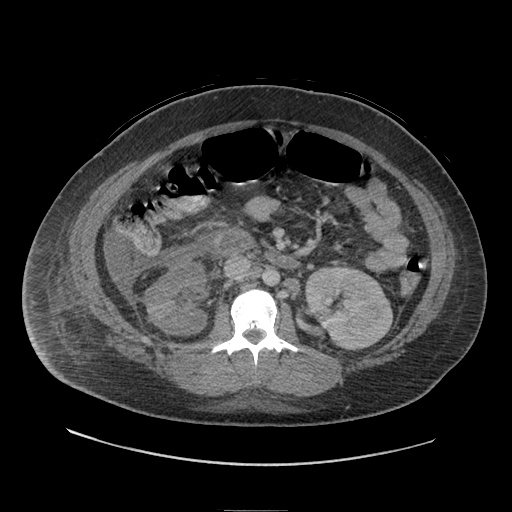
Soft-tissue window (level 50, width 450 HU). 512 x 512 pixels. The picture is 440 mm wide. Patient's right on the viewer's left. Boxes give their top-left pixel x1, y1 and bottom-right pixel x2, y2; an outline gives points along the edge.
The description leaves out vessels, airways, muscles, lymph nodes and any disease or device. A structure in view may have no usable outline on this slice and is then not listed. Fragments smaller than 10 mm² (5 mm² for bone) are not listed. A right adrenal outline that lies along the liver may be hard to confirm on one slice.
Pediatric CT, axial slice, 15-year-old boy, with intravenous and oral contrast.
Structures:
The vertebral canal is at x1=245 y1=328 x2=262 y2=341. The duodenum is at x1=214 y1=227 x2=254 y2=254; outline [268, 248, 273, 248, 279, 253, 297, 261, 300, 264, 299, 266, 293, 270, 287, 270, 272, 264, 264, 256, 264, 252]. Small bowel: x1=245 y1=195 x2=281 y2=222; outline [373, 177, 382, 180, 388, 197, 397, 205, 401, 217, 398, 229, 410, 244, 405, 261, 399, 267, 380, 273, 369, 270, 365, 265, 368, 255, 378, 249, 380, 244, 367, 234, 357, 211, 340, 207, 334, 203, 348, 186, 365, 187]. Large bowel: outline [264, 124, 294, 126, 362, 152, 371, 158, 369, 181, 363, 187, 330, 184, 279, 168, 261, 179, 228, 182, 223, 192, 204, 209, 155, 225, 162, 239, 155, 256, 142, 254, 130, 237, 112, 227, 116, 214, 197, 143, 225, 132]; x1=399 y1=252 x2=425 y2=299. Right kidney: outline [181, 261, 196, 261, 203, 266, 206, 286, 199, 308, 208, 315, 208, 322, 195, 334, 175, 336, 163, 332, 152, 323, 144, 305, 144, 293, 151, 284]. The left kidney is at outline [338, 266, 354, 268, 373, 278, 390, 306, 393, 316, 391, 325, 378, 341, 366, 347, 345, 349, 339, 346, 308, 305, 305, 294, 308, 278, 315, 272]. The bone is at outline [250, 290, 261, 290, 271, 296, 276, 307, 274, 333, 280, 339, 297, 348, 297, 350, 294, 351, 283, 347, 277, 351, 275, 348, 268, 349, 264, 347, 258, 352, 258, 358, 255, 363, 253, 354, 247, 347, 234, 350, 229, 354, 226, 349, 212, 351, 215, 346, 233, 337, 235, 327, 231, 315, 232, 305, 238, 296] with a hole [254, 325, 265, 332, 265, 337, 255, 345, 242, 335, 246, 329, 252, 328]. The body surface (skin) is at outline [258, 83, 296, 86, 365, 102, 401, 123, 437, 157, 471, 212, 485, 260, 485, 309, 470, 348, 431, 390, 415, 401, 378, 415, 323, 425, 242, 427, 173, 421, 130, 411, 63, 383, 38, 358, 28, 338, 22, 313, 26, 259, 50, 206, 83, 164, 147, 112, 202, 90].